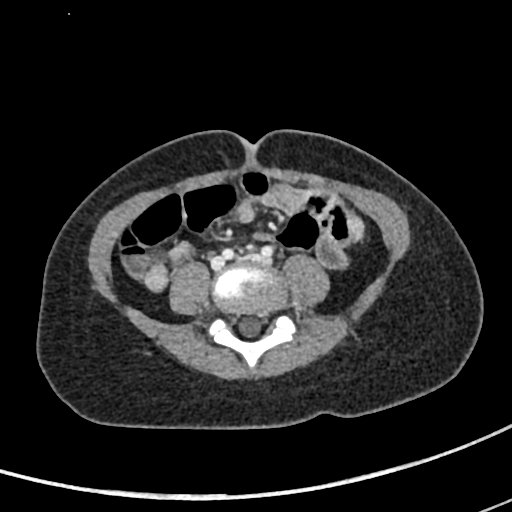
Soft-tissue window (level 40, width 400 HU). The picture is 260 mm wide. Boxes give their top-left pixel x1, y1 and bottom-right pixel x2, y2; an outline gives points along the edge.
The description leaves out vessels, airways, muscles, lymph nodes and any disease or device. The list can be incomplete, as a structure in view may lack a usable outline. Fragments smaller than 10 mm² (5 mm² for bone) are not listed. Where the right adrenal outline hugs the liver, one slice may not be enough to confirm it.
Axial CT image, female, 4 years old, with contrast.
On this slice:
Small intestine: x1=145 y1=262 x2=168 y2=292; x1=168 y1=240 x2=192 y2=267; outline [249, 170, 261, 171, 271, 180, 293, 188, 326, 188, 338, 195, 359, 216, 364, 229, 362, 238, 347, 249, 348, 264, 342, 269, 331, 269, 320, 263, 316, 256, 316, 246, 321, 225, 307, 211, 298, 210, 287, 215, 280, 209, 253, 201, 251, 207, 254, 218, 247, 223, 240, 222, 236, 208, 248, 196, 240, 179]
Large intestine: outline [224, 182, 235, 187, 235, 207, 211, 223, 207, 237, 188, 230, 184, 215, 179, 231, 161, 244, 166, 252, 166, 261, 152, 264, 142, 280, 126, 271, 120, 258, 118, 240, 121, 232, 136, 216, 161, 197, 172, 193, 181, 196, 183, 215, 185, 191]; outline [300, 211, 305, 212, 313, 217, 319, 226, 316, 244, 311, 251, 305, 252, 299, 249, 287, 250, 275, 242, 264, 242, 253, 238, 252, 235, 254, 232, 264, 232, 270, 234, 277, 233, 291, 215]
Bones: outline [282, 316, 288, 318, 293, 324, 294, 331, 291, 334, 291, 339, 276, 344, 262, 352, 252, 366, 249, 365, 247, 360, 239, 351, 227, 345, 218, 343, 210, 332, 212, 324, 217, 320, 221, 320, 224, 323, 225, 328, 238, 340, 247, 343, 258, 342, 272, 333, 277, 326, 277, 320]; outline [239, 269, 247, 270, 248, 272, 254, 270, 259, 271, 259, 276, 261, 279, 258, 279, 256, 281, 250, 279, 242, 281, 239, 285, 240, 294, 237, 296, 220, 296, 217, 292, 218, 282, 228, 273]
Skin surface: outline [290, 129, 325, 134, 364, 150, 415, 185, 449, 219, 475, 264, 483, 296, 481, 328, 460, 371, 439, 389, 383, 411, 360, 417, 320, 417, 276, 429, 131, 429, 99, 425, 74, 412, 51, 388, 36, 351, 44, 269, 52, 245, 69, 216, 93, 189, 117, 169, 175, 138, 206, 130, 224, 130, 254, 138]